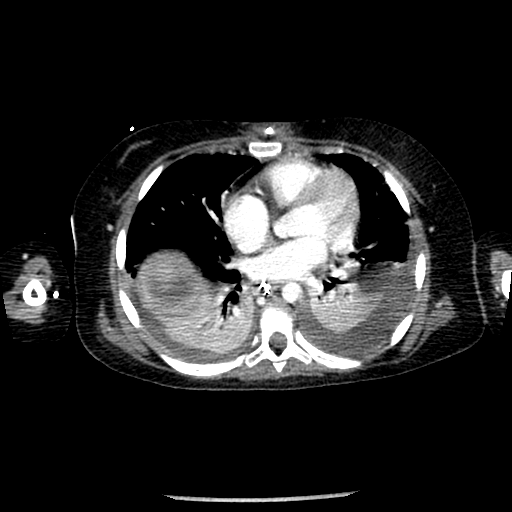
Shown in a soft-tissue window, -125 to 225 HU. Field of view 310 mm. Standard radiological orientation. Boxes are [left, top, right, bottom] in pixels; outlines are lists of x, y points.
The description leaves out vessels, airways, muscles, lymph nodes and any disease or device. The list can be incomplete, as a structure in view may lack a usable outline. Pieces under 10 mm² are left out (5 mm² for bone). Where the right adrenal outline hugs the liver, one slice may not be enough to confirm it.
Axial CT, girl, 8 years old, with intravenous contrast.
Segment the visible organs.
Spinal canal at [269, 331, 288, 347]. The right lung is at outline 195,154 228,154 254,160 221,192 219,214 208,206 205,197 201,198 202,205 228,244 228,260 224,261 219,255 216,261 224,270 238,273 237,280 232,282 208,277 185,249 174,245 151,249 130,267 127,265 128,232 138,205 167,168. The left lung is at outline 333,154 356,156 372,166 396,198 405,214 404,223 408,230 407,250 402,261 365,262 359,254 361,248 358,238 362,226 360,193 352,176 342,167 326,159. Heart at outline 283,156 309,158 340,168 350,175 357,191 359,208 353,242 341,260 308,277 295,280 252,278 242,269 227,237 222,219 224,205 236,189. Esophagus: outline 262,280 268,280 273,282 278,288 278,296 269,300 266,299 263,295 254,292 251,288 251,283 254,281. Liver at outline 156,255 174,255 184,259 188,264 187,273 181,279 171,283 154,283 149,278 147,270 151,259. Bones at outline 32,279 36,279 39,281 45,290 46,294 45,300 38,306 32,306 26,303 23,298 23,290; outline 122,230 125,234 125,258 123,265 120,268 117,264 115,252 117,239; outline 121,290 127,296 137,313 139,325 138,327 136,327 129,320 123,309 119,298; outline 159,167 161,167 159,174 144,195 141,198 139,198 138,196 143,183 148,176; outline 271,308 278,308 291,318 293,341 302,350 304,348 296,340 295,333 298,331 306,341 324,353 356,361 359,364 348,368 333,368 313,358 306,363 290,356 284,360 284,365 278,371 270,359 264,358 249,366 244,358 239,365 227,371 210,376 197,376 178,371 162,357 164,355 186,363 218,364 232,362 240,356 247,356 261,345 260,321 264,312 with a hole 277,330 287,338 287,346 278,357 268,346 269,337; outline 252,142 278,143 281,147 280,150 274,155 256,156 250,151 250,144; outline 385,172 389,173 403,190 408,202 408,212 403,208 398,198 391,189 386,180; outline 409,315 411,315 412,318 406,331 398,341 392,344 392,336 396,328; outline 420,254 422,254 425,258 425,273 422,284 418,288 415,280 415,268 417,259; [501, 270, 510, 297]. Skin surface: outline 339,116 374,120 410,135 452,178 478,230 510,234 510,300 497,328 467,349 418,369 380,379 285,391 200,391 167,387 120,373 98,360 73,333 45,343 23,341 15,335 1,299 1,253 25,242 40,241 68,258 73,244 72,209 78,192 100,160 124,137 140,128 175,120 285,122.